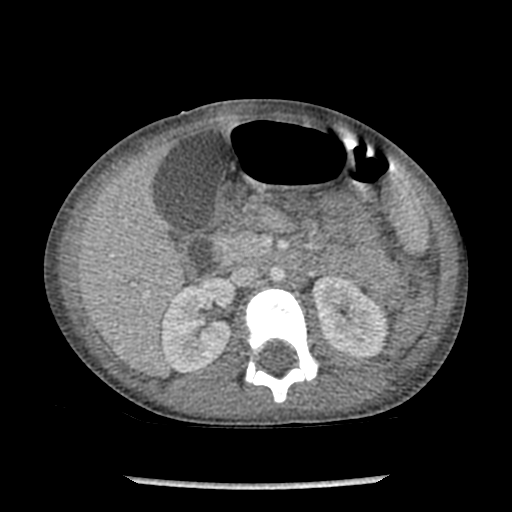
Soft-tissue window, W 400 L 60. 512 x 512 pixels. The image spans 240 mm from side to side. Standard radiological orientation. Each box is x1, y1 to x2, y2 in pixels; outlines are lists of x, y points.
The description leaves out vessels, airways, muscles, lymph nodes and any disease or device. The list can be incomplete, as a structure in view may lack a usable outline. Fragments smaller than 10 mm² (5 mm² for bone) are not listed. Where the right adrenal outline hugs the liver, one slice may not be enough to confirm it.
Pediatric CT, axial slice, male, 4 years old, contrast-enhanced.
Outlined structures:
[{"structure": "spinal canal", "location": ["outline [278, 339, 287, 342, 294, 348, 296, 353, 296, 362, 295, 365, 287, 372, 280, 375, 275, 375, 263, 369, 260, 362, 260, 355, 262, 348, 268, 342]"]},
{"structure": "liver", "location": ["outline [163, 143, 167, 147, 149, 183, 149, 194, 156, 219, 167, 231, 184, 285, 169, 299, 161, 314, 159, 354, 169, 373, 157, 375, 136, 369, 122, 360, 96, 327, 82, 292, 79, 253, 88, 216, 98, 196, 140, 155]"]},
{"structure": "gallbladder", "location": ["outline [211, 128, 222, 130, 230, 149, 229, 165, 217, 187, 214, 217, 206, 228, 198, 231, 176, 229, 163, 222, 157, 212, 152, 194, 154, 179, 165, 154, 176, 142, 194, 132]"]},
{"structure": "spleen", "location": ["outline [392, 176, 396, 176, 407, 188, 421, 216, 426, 234, 426, 244, 419, 251, 413, 252, 406, 247, 387, 208, 386, 183]"]},
{"structure": "stomach", "location": ["outline [268, 117, 339, 134, 349, 154, 348, 175, 335, 183, 310, 187, 273, 187, 242, 175, 233, 163, 230, 131, 244, 120]"]},
{"structure": "pancreas", "location": ["outline [221, 231, 256, 232, 259, 240, 259, 253, 251, 259, 226, 267, 221, 267, 218, 263, 216, 247, 210, 237, 210, 233]"]},
{"structure": "duodenum", "location": ["outline [191, 236, 204, 236, 207, 238, 211, 243, 217, 257, 217, 267, 215, 271, 200, 279, 192, 279, 189, 276, 180, 255, 179, 246, 181, 241]"]},
{"structure": "right kidney", "location": ["outline [211, 278, 227, 280, 234, 288, 228, 305, 213, 313, 215, 320, 229, 325, 228, 342, 223, 351, 202, 368, 192, 372, 176, 371, 169, 365, 163, 349, 162, 332, 166, 312, 183, 290]"]},
{"structure": "left kidney", "location": ["outline [326, 277, 343, 280, 381, 307, 386, 333, 375, 355, 367, 358, 351, 355, 331, 346, 325, 339, 318, 320, 314, 287, 318, 280]"]},
{"structure": "skeleton", "location": ["outline [267, 289, 280, 289, 294, 297, 303, 315, 309, 354, 317, 364, 315, 376, 310, 380, 305, 378, 293, 382, 287, 388, 284, 400, 280, 402, 275, 401, 268, 386, 256, 385, 246, 380, 248, 364, 251, 361, 256, 371, 260, 370, 279, 380, 299, 367, 297, 352, 286, 340, 270, 338, 256, 349, 250, 345, 251, 332, 246, 321, 246, 309, 254, 296]"]},
{"structure": "outer skin contour", "location": ["outline [240, 99, 304, 102, 361, 122, 406, 153, 430, 177, 453, 210, 463, 234, 468, 262, 463, 318, 455, 341, 436, 373, 400, 405, 376, 415, 333, 425, 275, 428, 189, 425, 150, 412, 120, 395, 79, 358, 58, 327, 46, 296, 44, 253, 56, 214, 80, 177, 113, 145, 152, 122, 205, 104]"]}]